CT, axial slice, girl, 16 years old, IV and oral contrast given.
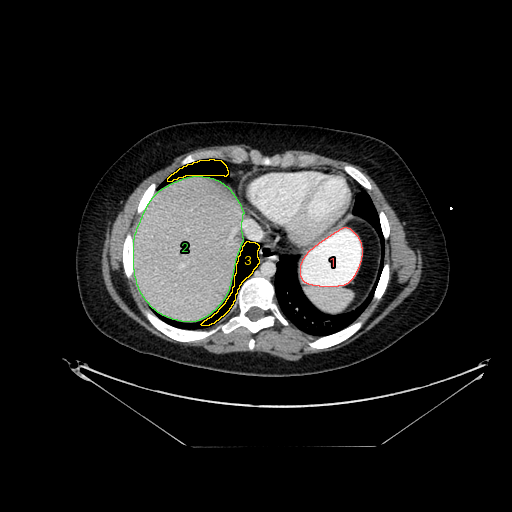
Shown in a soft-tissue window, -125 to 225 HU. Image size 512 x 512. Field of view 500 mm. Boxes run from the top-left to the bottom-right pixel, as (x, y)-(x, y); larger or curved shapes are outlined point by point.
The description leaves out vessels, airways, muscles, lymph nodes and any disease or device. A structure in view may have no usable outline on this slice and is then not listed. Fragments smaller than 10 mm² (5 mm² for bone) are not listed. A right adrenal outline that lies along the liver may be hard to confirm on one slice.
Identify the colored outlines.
1: stomach
2: liver
3: right lung
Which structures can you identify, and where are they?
Liver: outline (192, 176) (213, 178) (231, 190) (244, 212) (241, 222) (243, 241) (229, 290) (222, 302) (199, 320) (181, 321) (157, 312) (140, 293) (133, 269) (133, 239) (151, 198) (169, 184)
Right lung: outline (209, 159) (221, 160) (226, 165) (228, 174) (226, 176) (186, 175) (174, 179) (172, 181) (167, 181) (167, 178) (179, 168) (199, 160); outline (246, 241) (255, 242) (259, 245) (257, 251) (259, 263) (252, 273) (239, 286) (235, 295) (235, 300) (229, 310) (214, 323) (209, 325) (201, 325) (200, 324) (204, 320) (210, 317) (218, 310) (232, 291) (232, 287) (234, 285) (234, 275) (236, 272) (236, 263) (242, 246)
Heart: outline (300, 170) (339, 174) (345, 178) (351, 193) (350, 204) (341, 216) (321, 235) (301, 248) (295, 246) (284, 230) (265, 217) (244, 193) (247, 184) (260, 174)
Vertebral canal: outline (252, 307) (258, 307) (261, 309) (263, 311) (263, 316) (257, 320) (250, 319) (248, 316) (248, 310)
Esophagus: outline (266, 245) (273, 247) (278, 253) (277, 261) (270, 259) (264, 259) (261, 261) (259, 251) (261, 247)
Left lung: outline (282, 256) (295, 257) (295, 273) (299, 287) (309, 303) (326, 316) (321, 321) (324, 326) (328, 324) (330, 328) (326, 333) (321, 333) (315, 329) (310, 331) (307, 326) (298, 326) (282, 310) (276, 295) (275, 285) (276, 272) (278, 269) (277, 264); outline (357, 310) (359, 311) (358, 315) (346, 325) (334, 320) (337, 316) (348, 314) (350, 312) (355, 312); outline (362, 192) (364, 192) (369, 197) (377, 213) (377, 217) (379, 219) (379, 229) (377, 229) (364, 217) (361, 215) (357, 215) (354, 212) (356, 197)
Stomach: outline (343, 227) (350, 228) (358, 236) (362, 247) (361, 261) (353, 278) (348, 283) (338, 286) (319, 286) (304, 282) (300, 276) (300, 264) (304, 256) (319, 242)
Spleen: outline (304, 286) (346, 289) (353, 292) (353, 297) (342, 311) (338, 313) (328, 313) (321, 310) (314, 304) (305, 293) (303, 289)
Bone: outline (128, 236) (132, 240) (133, 268) (129, 275) (126, 274) (123, 263) (123, 245); outline (152, 184) (154, 186) (154, 192) (152, 196) (145, 207) (141, 211) (138, 211) (138, 205) (142, 196); outline (150, 316) (153, 316) (169, 326) (181, 330) (210, 333) (204, 338) (198, 340) (179, 341) (171, 338) (160, 331) (150, 321); (184, 156)-(192, 163); outline (257, 277) (264, 278) (272, 286) (273, 294) (271, 296) (271, 302) (287, 323) (284, 324) (269, 307) (267, 309) (262, 309) (257, 305) (252, 305) (243, 314) (250, 321) (257, 321) (267, 316) (271, 316) (273, 318) (273, 324) (263, 327) (256, 332) (252, 332) (241, 325) (225, 333) (222, 327) (233, 318) (239, 317) (241, 314) (239, 295) (242, 287) (247, 281); (249, 340)-(254, 348); (265, 160)-(268, 163); outline (355, 324) (359, 324) (359, 327) (350, 336) (339, 343) (325, 348) (315, 348) (310, 345) (323, 337) (335, 334); outline (346, 167) (350, 167) (357, 170) (369, 182) (370, 187) (368, 188) (362, 185) (346, 170); outline (385, 266) (388, 267) (389, 271) (388, 281) (383, 293) (380, 297) (378, 297) (375, 294) (375, 291); outline (382, 212) (385, 215) (390, 228) (389, 234) (387, 236) (384, 235) (380, 222) (380, 214)
Body surface (skin): outline (215, 120) (319, 126) (364, 134) (389, 145) (416, 179) (445, 238) (449, 280) (437, 310) (392, 345) (367, 359) (340, 369) (289, 377) (238, 375) (192, 367) (141, 353) (100, 331) (84, 310) (76, 279) (78, 230) (93, 189) (104, 173) (146, 135) (173, 124)